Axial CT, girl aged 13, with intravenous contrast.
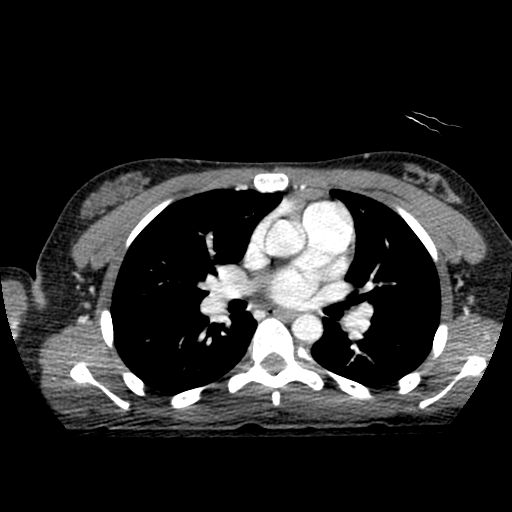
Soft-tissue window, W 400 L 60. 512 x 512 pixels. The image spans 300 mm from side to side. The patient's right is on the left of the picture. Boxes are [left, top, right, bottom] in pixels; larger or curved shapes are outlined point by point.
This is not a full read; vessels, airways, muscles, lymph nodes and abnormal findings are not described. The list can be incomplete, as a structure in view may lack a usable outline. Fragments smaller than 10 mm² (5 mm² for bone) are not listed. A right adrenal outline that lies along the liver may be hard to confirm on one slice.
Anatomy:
- Right breast: outline 128,172 143,172 149,175 151,178 149,186 98,219 84,223 80,218 80,205 85,197 102,181; 6.8 cm²
- Right lung: outline 214,190 251,190 260,194 276,194 280,199 255,224 243,254 236,261 224,263 216,260 213,227 205,233 197,231 205,242 206,260 213,270 193,284 205,293 198,309 206,320 194,341 203,343 207,348 213,339 209,332 212,326 220,328 222,337 229,335 232,329 229,308 233,300 244,303 243,310 255,321 255,327 243,354 224,373 202,385 167,391 139,377 118,351 112,319 114,290 126,255 140,233 173,204 with a hole 184,332 186,337 178,350 177,342; 67.9 cm²
- Heart: outline 284,199 290,202 295,214 312,202 338,200 348,210 353,223 354,251 343,277 341,298 319,309 298,311 278,305 257,288 244,267 254,230; 33.2 cm²
- Spinal canal: [262, 353, 285, 373]
- Esophagus: [266, 307, 293, 318]
- Left lung: outline 339,190 373,200 398,216 425,249 437,276 439,316 431,346 415,367 385,383 363,383 347,377 325,367 312,354 312,348 324,334 327,319 338,326 344,335 342,341 352,352 344,366 348,367 360,356 373,367 376,362 360,348 372,325 375,309 372,293 384,286 398,284 391,279 374,280 382,264 381,259 362,285 347,278 356,258 358,237 351,210 335,194 with a hole 384,236 390,243 387,255 383,244; 44.2 cm²
- Left breast: outline 406,162 422,166 441,175 462,197 463,203 460,206 457,206 443,201 406,180 402,174 403,165; 4.4 cm²
- Bones: outline 79,362 84,362 86,364 86,367 91,376 100,385 122,401 126,402 128,404 127,408 125,409 117,404 99,386 87,381 82,383 77,382 70,375 70,371; [100, 310, 112, 346]; outline 126,372 133,374 142,382 142,395 139,395 134,392 126,384 123,377 124,373; outline 168,200 169,202 141,229 127,245 126,242 129,235 139,222 155,207; outline 196,388 202,389 198,394 198,399 193,403 179,408 175,407 172,404 172,400 176,395; outline 268,318 274,318 283,325 292,341 295,361 304,369 319,376 322,381 319,389 314,389 299,380 289,381 280,387 270,387 252,380 233,392 229,390 228,383 230,379 247,372 254,365 252,357 253,338 258,326 with a hole 273,351 286,362 284,369 275,376 270,375 259,364 264,357; [254, 173, 288, 191]; [272, 391, 279, 405]; [298, 347, 310, 359]; outline 329,372 362,385 366,388 370,397 353,397 340,387 338,382 328,373; outline 398,208 404,210 412,216 429,236 436,250 436,259 431,255 422,241 401,215; [399, 373, 419, 393]; outline 473,355 482,357 485,361 484,367 477,375 466,375 457,379 442,396 424,407 420,407 421,402 436,396 444,390 461,371 464,364 468,360 468,356; [433, 325, 447, 357]
- Skin surface: outline 374,151 412,152 452,168 475,189 511,240 510,289 495,346 485,364 484,375 444,427 68,428 56,416 29,375 16,346 1,289 1,268 16,266 30,270 34,266 64,205 86,181 108,168 143,158 308,162